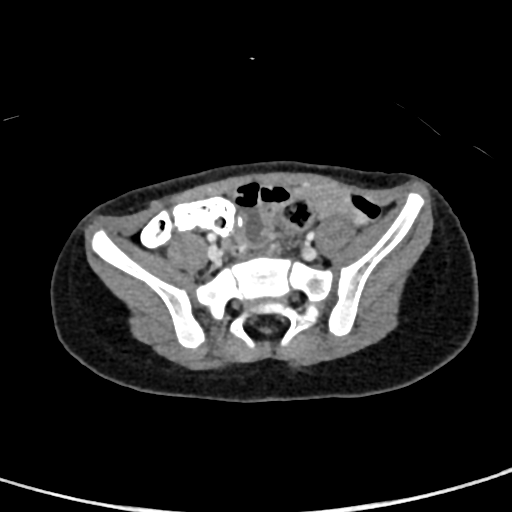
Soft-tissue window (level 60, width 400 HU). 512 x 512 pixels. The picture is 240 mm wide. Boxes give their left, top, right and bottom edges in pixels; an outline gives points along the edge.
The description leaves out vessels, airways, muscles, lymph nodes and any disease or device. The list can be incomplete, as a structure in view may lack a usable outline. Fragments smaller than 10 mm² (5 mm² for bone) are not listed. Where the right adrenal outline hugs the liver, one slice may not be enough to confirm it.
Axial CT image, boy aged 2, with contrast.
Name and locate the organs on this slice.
The small intestine is at outline (248, 181) (281, 184) (290, 188) (289, 198) (272, 215) (278, 235) (260, 251) (231, 258) (225, 253) (217, 234) (175, 229) (169, 209) (171, 205) (225, 194). Large intestine: left=140, top=209, right=173, bottom=248; outline (325, 184) (336, 184) (362, 195) (382, 208) (381, 215) (376, 221) (363, 228) (357, 227) (349, 217) (336, 214) (319, 220) (301, 234) (288, 235) (282, 232) (275, 224) (274, 217) (290, 199) (293, 188). Bones: outline (101, 230) (141, 268) (163, 282) (185, 292) (190, 303) (191, 314) (203, 333) (204, 339) (202, 342) (194, 348) (182, 345) (176, 334) (172, 316) (158, 293) (143, 280) (106, 261) (94, 250) (92, 247) (93, 237); outline (256, 258) (290, 260) (315, 270) (329, 271) (332, 275) (329, 291) (324, 298) (317, 301) (311, 301) (302, 289) (292, 288) (279, 296) (251, 299) (231, 297) (225, 302) (221, 318) (215, 317) (210, 307) (198, 300) (196, 290) (210, 282) (224, 269); left=230, top=316, right=253, bottom=347; outline (267, 304) (280, 304) (284, 308) (289, 308) (293, 310) (299, 316) (304, 316) (308, 308) (312, 305) (316, 309) (317, 314) (315, 316) (314, 321) (307, 327) (296, 333) (286, 344) (283, 345) (282, 340) (290, 328) (291, 321) (286, 315) (280, 312) (263, 311) (260, 309); outline (411, 193) (421, 197) (422, 205) (404, 236) (373, 267) (366, 278) (349, 331) (343, 335) (336, 335) (330, 330) (329, 320) (339, 299) (338, 285) (342, 268) (356, 262) (380, 240) (400, 214). The skin surface is at outline (268, 160) (295, 160) (409, 174) (430, 184) (445, 199) (467, 237) (479, 284) (479, 313) (475, 330) (453, 359) (418, 381) (384, 393) (363, 397) (236, 403) (172, 397) (131, 389) (101, 377) (66, 350) (52, 319) (50, 284) (62, 247) (76, 225) (91, 210) (131, 190) (178, 176) (218, 166).